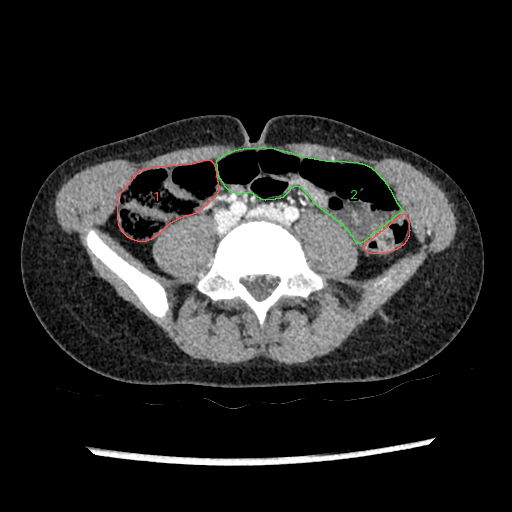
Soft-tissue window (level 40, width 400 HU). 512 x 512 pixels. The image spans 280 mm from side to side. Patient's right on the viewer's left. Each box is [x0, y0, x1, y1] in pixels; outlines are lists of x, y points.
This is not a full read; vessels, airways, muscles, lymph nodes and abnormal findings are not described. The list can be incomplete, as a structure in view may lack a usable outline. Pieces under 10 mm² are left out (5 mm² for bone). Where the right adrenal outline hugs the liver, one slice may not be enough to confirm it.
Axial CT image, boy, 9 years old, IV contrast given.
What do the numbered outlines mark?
1: large bowel
2: small bowel
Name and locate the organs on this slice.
- Small bowel: outline 258,147 326,161 365,164 385,181 402,211 370,237 357,243 339,222 298,186 292,187 283,197 265,200 250,192 229,191 218,176 216,160 234,150; area 27.1 cm²
- Large bowel: outline 202,160 211,160 215,165 219,189 212,200 196,213 171,222 158,235 146,241 131,239 121,231 117,219 118,196 139,171 153,166 190,164; outline 401,214 405,214 409,222 409,236 405,243 397,249 387,252 367,252 363,248 364,243 381,231; area 20.2 cm²
- Bone: outline 90,231 93,231 124,261 153,279 162,287 167,302 167,309 162,316 160,317 153,314 143,304 134,291 89,248 87,236; outline 255,221 273,223 290,234 299,243 309,269 322,281 320,288 312,288 305,297 282,294 267,309 261,323 254,310 239,296 213,300 198,288 199,282 211,269 220,242 234,228 with a hole 253,274 277,275 281,281 269,297 259,302 238,281 242,276
- Body surface (skin): outline 296,114 336,120 422,156 445,172 469,202 483,249 481,286 464,325 439,353 405,375 381,381 211,387 115,380 82,365 54,341 37,318 26,295 21,244 34,199 44,181 60,164 86,150 186,118 228,116 251,133 256,133 275,118